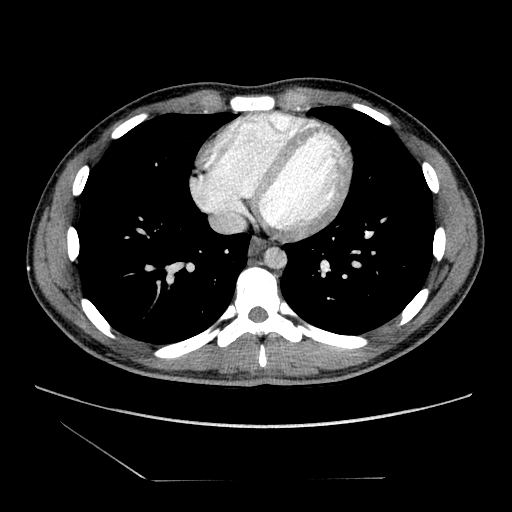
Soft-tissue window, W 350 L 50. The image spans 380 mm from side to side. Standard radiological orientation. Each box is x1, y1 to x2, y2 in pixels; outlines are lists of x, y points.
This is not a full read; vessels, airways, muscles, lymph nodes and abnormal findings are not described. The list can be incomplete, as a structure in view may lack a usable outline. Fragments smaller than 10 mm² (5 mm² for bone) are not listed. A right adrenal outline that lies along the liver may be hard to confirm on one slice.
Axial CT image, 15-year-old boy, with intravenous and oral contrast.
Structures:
The right lung is at outline [224, 113, 233, 117, 212, 131, 199, 146, 187, 175, 187, 187, 193, 203, 205, 215, 207, 224, 215, 233, 223, 236, 246, 234, 249, 237, 245, 264, 237, 274, 231, 298, 208, 327, 184, 339, 153, 343, 131, 337, 110, 324, 88, 298, 82, 284, 78, 225, 82, 212, 80, 197, 90, 172, 119, 138, 144, 122, 165, 114] with a hole [137, 225, 147, 231, 149, 239, 135, 231] with a hole [180, 260, 192, 261, 196, 268, 190, 274, 185, 270, 178, 272, 166, 292, 163, 267] with a hole [145, 263, 152, 263, 157, 269, 145, 272] with a hole [129, 271, 136, 273, 133, 276, 120, 277] with a hole [158, 278, 162, 280, 160, 296, 144, 320, 142, 318, 155, 295]. The heart is at outline [274, 110, 325, 122, 345, 139, 351, 151, 352, 173, 343, 203, 327, 225, 291, 242, 272, 239, 250, 225, 243, 232, 220, 233, 212, 228, 207, 214, 198, 207, 190, 190, 196, 156, 215, 131, 240, 115]. The spinal canal is at x1=248 y1=306 x2=267 y2=322. Esophagus: x1=250 y1=239 x2=266 y2=253. The left lung is at outline [325, 106, 355, 110, 389, 128, 419, 165, 431, 194, 433, 239, 431, 261, 423, 284, 396, 315, 361, 333, 336, 333, 309, 323, 290, 306, 280, 286, 288, 263, 284, 246, 305, 240, 330, 225, 342, 209, 352, 186, 355, 171, 352, 146, 332, 123, 311, 113, 312, 109] with a hole [385, 215, 388, 220, 381, 224, 379, 219] with a hole [365, 229, 375, 232, 368, 240, 363, 238] with a hole [352, 249, 362, 252, 354, 255, 349, 252] with a hole [324, 257, 332, 270, 322, 278, 317, 270, 319, 261] with a hole [353, 259, 362, 263, 358, 270, 349, 264]. Skeleton at x1=67 y1=227 x2=79 y2=260; outline [84, 166, 86, 166, 88, 169, 88, 174, 85, 183, 82, 190, 78, 194, 74, 194, 72, 189, 75, 177]; outline [83, 300, 89, 301, 103, 317, 108, 324, 109, 332, 113, 336, 112, 337, 106, 335, 97, 328, 86, 315, 82, 307]; outline [141, 114, 144, 114, 145, 117, 140, 122, 120, 136, 112, 136, 113, 131, 117, 127, 131, 118]; outline [254, 267, 265, 270, 274, 277, 279, 302, 286, 304, 292, 312, 282, 313, 279, 308, 277, 313, 294, 327, 301, 326, 310, 332, 312, 328, 317, 328, 338, 335, 360, 337, 365, 343, 358, 348, 341, 348, 319, 342, 303, 332, 301, 338, 293, 342, 276, 332, 256, 331, 245, 332, 225, 346, 218, 344, 216, 334, 200, 347, 174, 358, 164, 358, 156, 354, 163, 347, 206, 331, 207, 336, 216, 330, 219, 333, 229, 325, 238, 313, 230, 317, 222, 316, 230, 306, 235, 306, 240, 275] with a hole [258, 305, 267, 312, 268, 317, 256, 323, 248, 318, 248, 312]; x1=231 y1=96 x2=273 y2=110; x1=258 y1=347 x2=266 y2=366; outline [355, 104, 367, 106, 381, 113, 389, 120, 389, 123, 382, 123, 367, 113, 355, 108]; outline [424, 289, 427, 291, 427, 296, 422, 306, 408, 321, 402, 323, 401, 321, 404, 309, 416, 295]; x1=422 y1=163 x2=438 y2=192; x1=433 y1=228 x2=445 y2=259. The outer skin contour is at outline [291, 78, 330, 78, 366, 88, 420, 121, 456, 160, 479, 205, 483, 255, 475, 279, 455, 311, 431, 336, 400, 357, 349, 379, 304, 387, 270, 385, 240, 389, 157, 381, 111, 367, 78, 346, 41, 307, 30, 287, 26, 269, 32, 218, 48, 180, 63, 157, 104, 118, 156, 90, 195, 82, 257, 86].